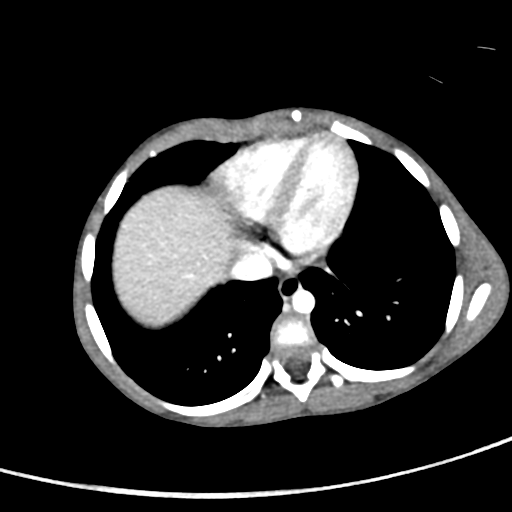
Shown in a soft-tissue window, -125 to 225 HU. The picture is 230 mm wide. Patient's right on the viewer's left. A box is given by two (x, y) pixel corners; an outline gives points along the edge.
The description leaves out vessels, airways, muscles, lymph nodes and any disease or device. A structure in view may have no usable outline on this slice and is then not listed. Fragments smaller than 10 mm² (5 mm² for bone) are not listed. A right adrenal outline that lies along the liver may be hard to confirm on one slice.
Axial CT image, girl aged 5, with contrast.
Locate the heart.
Outline (319, 132) (341, 139) (353, 156) (356, 182) (345, 219) (328, 247) (312, 261) (281, 272) (257, 270) (244, 259) (214, 196) (214, 174) (229, 159) (250, 146).
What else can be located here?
Right and left lungs: outline (196, 140) (231, 143) (236, 149) (198, 183) (165, 184) (142, 194) (125, 211) (115, 231) (110, 262) (111, 282) (121, 308) (136, 324) (149, 330) (174, 324) (211, 289) (233, 280) (254, 282) (275, 278) (280, 289) (285, 281) (296, 279) (308, 268) (319, 268) (328, 273) (328, 253) (344, 229) (358, 188) (358, 162) (349, 143) (354, 140) (396, 158) (424, 187) (439, 212) (453, 248) (455, 275) (445, 323) (436, 342) (420, 358) (403, 367) (365, 369) (345, 363) (316, 336) (310, 320) (316, 299) (298, 282) (291, 293) (280, 293) (281, 310) (269, 330) (269, 349) (255, 376) (237, 392) (212, 403) (181, 405) (157, 397) (139, 385) (115, 359) (94, 306) (91, 282) (96, 240) (105, 217) (135, 171) (161, 152)
Liver: outline (172, 187) (196, 190) (213, 198) (231, 233) (235, 257) (226, 274) (184, 312) (168, 322) (147, 325) (131, 314) (118, 293) (114, 278) (116, 241) (126, 215) (140, 200) (152, 192)
Esophagus: (278, 276)-(299, 297)
Spinal canal: (285, 354)-(309, 375)
Bones: (82, 236)-(93, 277); outline (88, 306) (90, 306) (94, 310) (99, 320) (109, 345) (109, 357) (107, 357) (102, 352) (92, 335) (86, 318) (86, 308); (104, 174)-(125, 209); outline (324, 350) (339, 361) (355, 368) (365, 370) (408, 368) (410, 370) (400, 377) (382, 381) (354, 381) (324, 363) (322, 374) (304, 400) (300, 400) (283, 386) (270, 372) (251, 399) (226, 411) (212, 415) (185, 415) (167, 406) (205, 406) (229, 398) (254, 379) (265, 361) (277, 362) (293, 384) (304, 384) (308, 379) (312, 356); outline (290, 322) (300, 323) (305, 328) (307, 332) (307, 338) (304, 341) (300, 343) (281, 343) (278, 340) (280, 328); (332, 122)-(367, 142); (397, 151)-(427, 184); (440, 206)-(459, 243); outline (458, 278) (461, 279) (463, 284) (461, 307) (455, 323) (449, 329) (446, 324) (446, 319) (454, 283); (467, 284)-(489, 319)
Skin surface: outline (284, 107) (313, 107) (346, 114) (395, 138) (416, 153) (446, 185) (510, 268) (510, 307) (494, 327) (458, 359) (416, 387) (371, 409) (229, 430) (201, 427) (167, 417) (140, 404) (113, 383) (93, 362) (80, 340) (74, 317) (74, 282) (78, 250) (86, 224) (98, 199) (125, 161) (142, 142) (159, 130) (190, 119) (242, 117)